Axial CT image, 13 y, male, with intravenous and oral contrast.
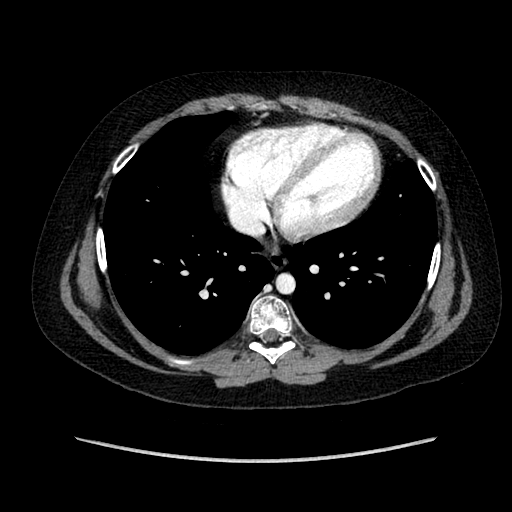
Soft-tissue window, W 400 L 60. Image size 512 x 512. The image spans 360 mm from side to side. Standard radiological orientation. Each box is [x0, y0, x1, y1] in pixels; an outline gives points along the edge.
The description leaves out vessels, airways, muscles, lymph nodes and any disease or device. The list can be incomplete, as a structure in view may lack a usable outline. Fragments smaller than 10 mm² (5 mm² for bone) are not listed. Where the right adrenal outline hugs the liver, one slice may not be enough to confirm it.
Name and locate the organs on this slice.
Right lung at outline 220,112 230,112 231,120 221,132 201,146 192,159 193,166 207,184 211,211 226,228 252,238 259,245 250,253 263,257 273,269 273,276 251,299 239,326 228,337 206,351 189,355 155,343 122,308 108,270 104,210 116,175 169,122 185,116 with a hole 153,257 163,264 155,264 151,260 with a hole 241,263 246,267 244,272 237,269 with a hole 181,269 188,269 190,274 181,276 with a hole 209,277 214,281 209,287 210,296 203,300 197,292. Heart: outline 312,122 356,128 374,140 380,156 381,176 373,197 350,222 297,242 274,234 247,235 233,228 227,218 220,181 222,158 230,143 242,132 257,126. Spinal canal at [264, 328, 281, 345]. The esophagus is at [269, 253, 285, 271]. Left lung at outline 407,160 416,166 435,204 437,229 425,284 407,318 385,338 365,347 340,347 329,343 311,333 296,313 292,303 296,278 290,270 287,252 297,244 303,245 317,236 359,220 377,200 397,168 with a hole 311,263 320,267 315,275 307,269 with a hole 351,265 359,269 351,272 348,269 with a hole 371,271 385,273 386,282 372,275 with a hole 325,291 331,294 328,300 323,298. Bones at [96, 230, 106, 270]; outline 132,143 137,144 135,151 128,160 117,171 114,172 113,168 115,162; [248, 294, 291, 334]; outline 253,342 260,344 266,349 278,348 285,342 292,342 294,346 278,356 275,361 271,363 264,355 252,349 249,346; outline 419,160 425,163 430,169 435,179 435,188 433,189 420,173 418,166; outline 437,245 439,245 439,264 437,267 437,272 433,283 429,287 428,274 432,262 434,249. Skin surface: outline 218,70 330,70 360,74 408,91 436,113 471,166 487,206 495,239 501,280 501,311 495,335 479,359 443,379 358,403 295,409 225,409 180,405 131,391 74,362 49,341 34,315 32,269 48,210 75,154 95,126 132,94 175,76.